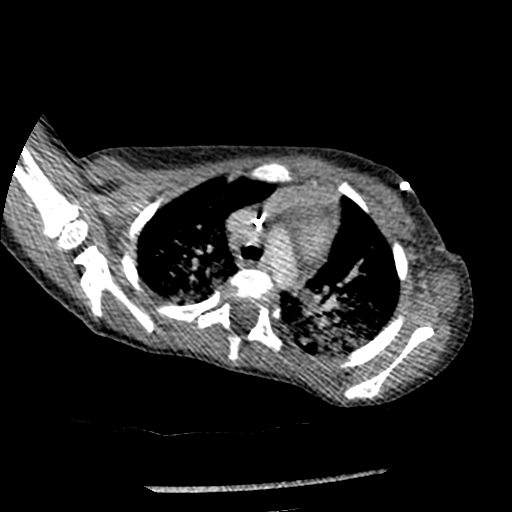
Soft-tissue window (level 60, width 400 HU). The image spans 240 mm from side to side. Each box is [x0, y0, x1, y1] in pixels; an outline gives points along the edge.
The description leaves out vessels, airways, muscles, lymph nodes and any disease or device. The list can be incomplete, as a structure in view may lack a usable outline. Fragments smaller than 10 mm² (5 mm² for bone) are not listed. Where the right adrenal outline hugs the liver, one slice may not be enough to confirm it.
Axial CT, female, 2 years old, IV and oral contrast given.
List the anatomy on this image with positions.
Spinal canal: [230, 300, 258, 332]. The right lung is at outline 218,174 245,175 274,186 272,194 263,203 236,212 228,223 235,241 258,247 261,255 257,260 243,264 205,299 182,304 160,299 146,288 138,275 135,253 138,235 163,204. Left lung at outline 343,197 365,211 389,242 400,280 399,301 392,317 373,338 334,343 318,353 309,354 295,344 281,321 280,295 289,292 302,296 315,311 330,306 321,302 318,295 309,294 305,284 328,251 338,226. Thymus: outline 319,184 326,185 334,190 338,196 338,199 336,201 324,204 308,203 289,207 278,211 265,219 264,218 266,205 276,192 295,186. Esophagus: [238, 260, 270, 273]. The bones are at outline 24,149 29,152 54,189 70,204 74,205 77,202 81,208 77,209 76,219 87,224 87,231 80,243 74,247 59,249 57,244 62,233 50,237 43,232 45,227 41,213 15,175 17,167 25,174 29,172 23,157; outline 90,246 95,246 105,258 109,274 117,288 135,307 148,316 153,324 153,329 151,331 148,331 131,310 107,287 104,287 101,290 99,297 101,314 95,315 93,313 91,300 87,297 80,284 86,267 83,264 74,263 74,260; [122, 254, 139, 289]; outline 158,201 158,206 153,214 137,232 133,234 132,237 129,234 129,231 131,225 140,212 149,205 157,203; outline 217,291 219,293 219,301 214,306 204,310 200,314 204,315 206,313 217,310 227,304 229,311 229,324 227,327 220,321 216,321 205,327 199,327 197,322 199,317 197,315 193,320 187,321 170,317 159,311 162,308 170,305 185,306 203,302 210,298; [229, 337, 239, 359]; [231, 269, 272, 297]; outline 260,306 268,311 267,315 271,331 281,343 279,349 277,350 259,340 250,339 248,337 249,333 258,322 258,317 261,310; [254, 164, 289, 180]; outline 343,183 346,183 363,200 367,207 366,209 364,209 353,199 339,190 339,187; outline 428,323 428,326 433,330 433,334 423,341 421,341 395,366 391,368 389,373 381,383 376,394 371,397 359,397 356,395 351,398 348,398 345,395 350,388 377,376 380,372 389,368 390,365 401,354 408,344 411,335 418,328 423,327; outline 397,321 401,322 397,334 394,336 394,339 391,340 378,354 376,354 362,364 353,366 346,364 353,359 353,354 358,349 372,341 385,328 393,322; [393, 245, 407, 277]. Skin surface at outline 44,126 79,153 122,146 298,145 344,150 391,169 412,188 445,242 467,269 473,314 464,343 441,372 406,395 379,405 341,407 285,383 237,373 194,359 150,353 96,333 47,293 1,246 1,208 14,171 31,135.